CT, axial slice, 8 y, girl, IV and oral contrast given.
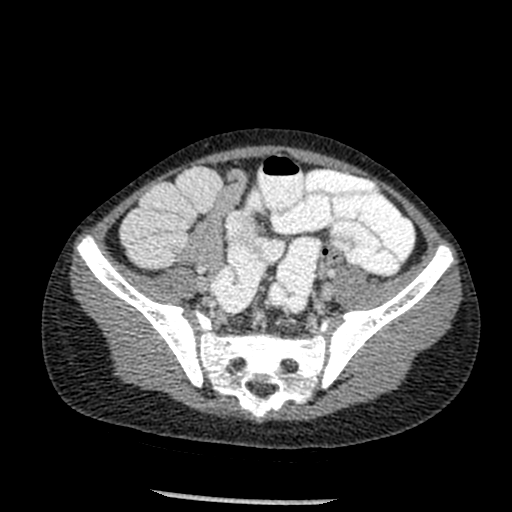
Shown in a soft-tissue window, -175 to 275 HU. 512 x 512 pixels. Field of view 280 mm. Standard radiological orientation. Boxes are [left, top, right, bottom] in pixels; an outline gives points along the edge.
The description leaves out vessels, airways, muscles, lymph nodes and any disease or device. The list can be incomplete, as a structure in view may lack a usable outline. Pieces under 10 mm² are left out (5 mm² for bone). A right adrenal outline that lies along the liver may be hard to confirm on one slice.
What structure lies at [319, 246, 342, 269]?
Large intestine.
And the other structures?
- Small intestine: outline 269,156 289,158 301,167 322,166 362,176 379,185 415,231 413,248 397,272 387,276 372,274 355,265 339,247 322,243 318,249 309,299 302,311 275,307 262,299 260,293 242,311 229,312 215,302 209,280 203,273 183,267 152,271 130,260 120,243 119,227 153,185 171,182 181,171 191,167 249,170
- Skeleton: outline 88,236 92,238 110,265 139,293 153,302 174,305 183,310 181,315 192,329 196,357 202,371 200,386 193,384 166,341 160,337 159,332 147,318 95,276 77,248; [196, 311, 211, 331]; outline 208,332 217,337 263,335 282,340 311,340 322,336 325,341 324,359 309,396 301,402 287,399 276,410 270,408 258,417 244,408 236,395 215,389 214,386 220,384 213,383 209,374 218,371 206,369 200,358 200,338 with a hole 235,357 242,357 246,364 236,376 231,376 225,367 with a hole 286,357 293,358 299,364 298,372 276,375 274,372 280,360 with a hole 254,379 274,383 279,389 267,399 258,398 246,387 247,382; outline 440,246 449,249 452,261 430,289 409,309 369,337 332,382 323,387 322,380 330,357 331,338 345,321 344,314 350,311 373,309 393,298 422,272
- Outer skin contour: outline 249,128 312,132 358,150 399,178 455,238 475,288 480,320 479,345 463,387 431,418 391,437 349,447 300,453 181,440 104,423 71,408 54,388 42,352 42,306 50,275 70,235 93,210 167,156 203,138